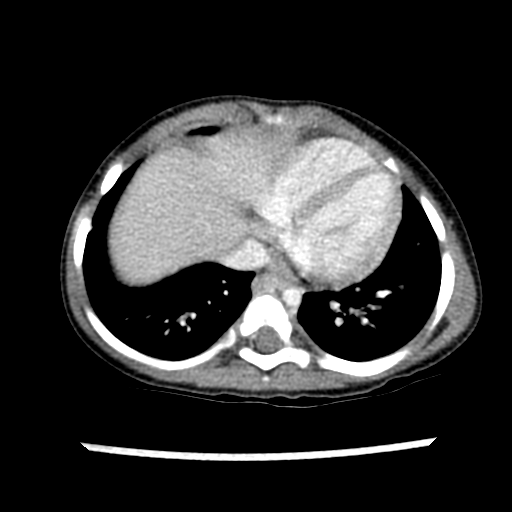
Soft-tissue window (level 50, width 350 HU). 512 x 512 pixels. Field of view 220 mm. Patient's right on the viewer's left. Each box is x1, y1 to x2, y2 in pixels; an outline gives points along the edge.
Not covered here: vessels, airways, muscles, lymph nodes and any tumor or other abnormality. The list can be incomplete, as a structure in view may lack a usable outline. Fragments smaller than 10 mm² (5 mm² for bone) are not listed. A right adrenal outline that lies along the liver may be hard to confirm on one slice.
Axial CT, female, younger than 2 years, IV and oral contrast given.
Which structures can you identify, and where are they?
| Label | Position |
|---|---|
| Right breast | outline [204, 99, 214, 99, 215, 101, 193, 107, 175, 115, 149, 131, 132, 144, 109, 167, 101, 179, 93, 197, 86, 202, 82, 201, 84, 193, 95, 173, 109, 154, 122, 141, 156, 114, 179, 104]; area 2.9 cm² |
| Right lung | outline [130, 168, 133, 171, 113, 206, 105, 230, 107, 264, 116, 282, 132, 289, 146, 288, 205, 263, 253, 274, 249, 284, 251, 295, 236, 319, 209, 346, 183, 359, 149, 355, 122, 341, 97, 315, 86, 289, 83, 259, 94, 214, 103, 196] with a hole [186, 311, 196, 314, 193, 320, 188, 320, 188, 331, 176, 321]; area 22.9 cm² |
| Liver | outline [241, 133, 263, 136, 279, 144, 285, 154, 252, 205, 247, 227, 235, 250, 223, 259, 199, 261, 152, 282, 133, 285, 123, 281, 111, 264, 108, 232, 114, 209, 126, 187, 143, 166, 167, 150, 205, 148]; area 31.6 cm² |
| Vertebral canal | x1=252 y1=327 x2=278 y2=354 |
| Esophagus | x1=252 y1=273 x2=277 y2=295 |
| Heart | outline [318, 138, 347, 140, 370, 153, 392, 176, 401, 200, 401, 217, 383, 258, 370, 272, 340, 288, 314, 287, 288, 267, 262, 209, 264, 194, 286, 160, 298, 148]; area 28.9 cm² |
| Left lung | outline [404, 189, 421, 207, 437, 242, 440, 273, 433, 307, 418, 331, 388, 353, 359, 360, 330, 353, 311, 337, 298, 319, 304, 296, 310, 292, 330, 292, 333, 295, 327, 305, 335, 315, 333, 324, 338, 328, 349, 316, 361, 326, 376, 328, 368, 315, 381, 310, 382, 303, 368, 301, 363, 305, 348, 304, 344, 307, 337, 297, 348, 288, 360, 292, 361, 284, 382, 264, 402, 222] with a hole [383, 287, 393, 292, 383, 301, 374, 299, 371, 295]; area 19.6 cm² |
| Left breast | outline [330, 108, 343, 110, 360, 118, 389, 136, 406, 150, 425, 169, 441, 189, 457, 216, 460, 229, 457, 231, 453, 228, 423, 185, 393, 153, 332, 112]; area 3.7 cm² |
| Bone | x1=73 y1=218 x2=90 y2=264; outline [89, 314, 95, 317, 120, 342, 146, 358, 157, 362, 183, 362, 196, 358, 217, 346, 225, 343, 229, 338, 231, 330, 234, 333, 234, 340, 230, 345, 224, 345, 220, 347, 209, 358, 199, 363, 187, 367, 168, 369, 146, 360, 141, 360, 132, 357, 114, 347, 106, 341, 95, 328, 88, 315]; x1=101 y1=164 x2=122 y2=193; outline [263, 295, 270, 295, 275, 300, 277, 300, 287, 314, 287, 320, 291, 325, 291, 330, 289, 337, 286, 340, 282, 338, 277, 331, 266, 322, 255, 331, 247, 335, 243, 335, 241, 333, 240, 325, 244, 320, 244, 315, 249, 305, 258, 296]; x1=240 y1=348 x2=309 y2=369; outline [396, 353, 401, 353, 402, 356, 388, 368, 378, 373, 366, 376, 356, 376, 328, 369, 320, 364, 321, 360, 326, 360, 331, 356, 350, 362, 370, 362]; x1=384 y1=158 x2=396 y2=170; x1=421 y1=197 x2=444 y2=239; outline [446, 254, 449, 255, 454, 267, 454, 284, 451, 295, 443, 313, 434, 323, 433, 322, 438, 312, 437, 303, 442, 279, 442, 259] |
| Body surface (skin) | outline [218, 94, 301, 98, 346, 108, 386, 130, 424, 163, 457, 209, 477, 263, 481, 309, 473, 330, 464, 342, 432, 367, 362, 397, 345, 401, 260, 401, 238, 397, 190, 397, 156, 389, 115, 369, 80, 338, 64, 305, 60, 262, 68, 223, 82, 193, 104, 159, 143, 122, 177, 104] |